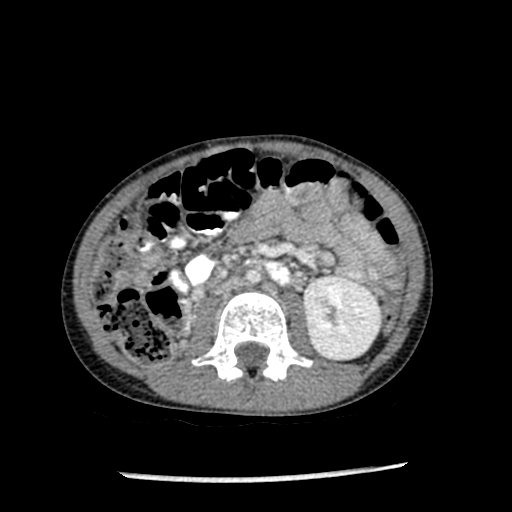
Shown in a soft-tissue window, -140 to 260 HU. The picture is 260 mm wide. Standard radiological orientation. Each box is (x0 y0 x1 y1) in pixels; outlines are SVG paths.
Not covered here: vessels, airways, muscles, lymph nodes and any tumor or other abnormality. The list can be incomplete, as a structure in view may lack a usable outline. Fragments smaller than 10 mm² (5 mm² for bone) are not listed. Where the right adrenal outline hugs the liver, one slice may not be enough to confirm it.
Axial CT, female, 7 years old, with intravenous and oral contrast.
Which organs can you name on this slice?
Large bowel, small bowel and left kidney.
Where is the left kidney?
Outline M330 275L347 278L365 287L375 297L380 309V326L374 340L362 355L349 361H333L319 355L312 346L306 326L304 291L312 281Z.
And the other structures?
Large bowel: outline M132 210L143 215L144 225L132 247L131 278L141 291L145 307L169 331L173 341H188L181 355L165 366L151 369L135 366L119 351L98 323L89 300V271L98 245L113 221Z; outline M340 169L345 170L358 178L382 204L398 232L400 239V243L398 245L391 247L387 245L369 221L360 212V201L352 189L350 181L348 179L338 177L336 174Z; (382 298 401 335)
Small bowel: outline M229 146L251 148L259 158L274 154L287 162L297 156H316L333 163L337 168L335 176L348 183L359 213L379 239L387 248L403 251L407 270L403 296L379 299L362 282L336 273V256L327 247H309L283 237L253 240L227 248L209 279L190 291L191 328L186 338H175L148 309L143 291L133 276L135 243L146 226L145 213L136 208V203L146 186L158 177Z; outline M251 257H266L282 263L292 273L294 277L293 282L287 288L282 289L260 265H243V261L246 258Z
Bone: outline M247 292L264 294L278 304L284 315L289 345L300 356L310 360L311 365L290 364L286 368L285 377L274 380L263 373L268 366L270 348L255 340H246L235 345L237 361L234 366L242 374L234 379H222L217 368L210 363L198 368L192 365V359L213 347L220 316L228 302Z
Body surface (skin): outline M263 134L301 136L339 150L377 171L408 200L425 232L433 275L429 315L413 353L393 378L366 397L338 409L304 416L249 417L177 411L141 403L111 390L81 363L70 344L62 317L64 267L81 226L115 185L150 161L194 143Z